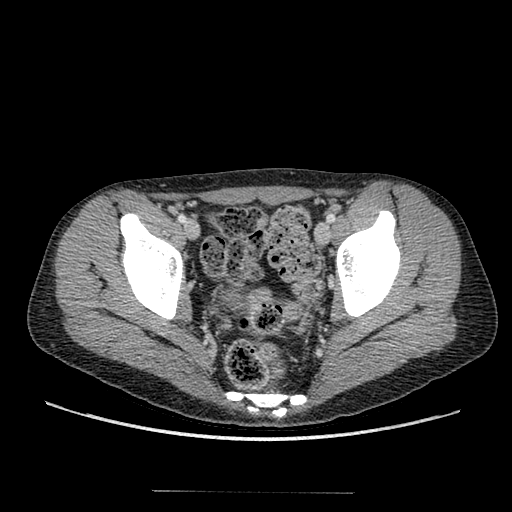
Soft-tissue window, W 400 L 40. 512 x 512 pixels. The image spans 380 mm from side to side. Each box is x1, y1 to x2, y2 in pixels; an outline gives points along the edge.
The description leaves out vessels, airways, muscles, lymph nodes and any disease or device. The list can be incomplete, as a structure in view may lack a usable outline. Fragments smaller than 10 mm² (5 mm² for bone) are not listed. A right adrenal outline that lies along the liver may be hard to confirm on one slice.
CT, axial slice, 15 y, boy, IV and oral contrast given.
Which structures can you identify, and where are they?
| Label | Position |
|---|---|
| Small intestine | outline [228, 206, 258, 207, 264, 214, 262, 236, 265, 246, 258, 261, 264, 272, 261, 279, 239, 285, 223, 283, 210, 277, 200, 263, 199, 249, 203, 239, 218, 231, 207, 216]; 23.3 cm² |
| Urinary bladder | x1=218 y1=289 x2=250 y2=312; 3.3 cm² |
| Rectum | outline [237, 339, 280, 342, 288, 346, 290, 350, 289, 366, 285, 375, 275, 386, 260, 391, 247, 391, 239, 389, 231, 383, 224, 368, 224, 356, 228, 346]; 16.0 cm² |
| Large intestine | outline [283, 203, 304, 207, 311, 219, 312, 227, 308, 236, 321, 262, 321, 269, 312, 285, 317, 298, 304, 308, 298, 318, 286, 323, 269, 337, 239, 331, 238, 316, 250, 312, 253, 302, 250, 290, 253, 288, 269, 286, 278, 298, 293, 302, 298, 300, 289, 289, 288, 282, 279, 277, 267, 261, 268, 221, 273, 210]; 33.2 cm² |
| Bones | outline [128, 213, 135, 214, 152, 235, 173, 246, 181, 256, 180, 289, 175, 314, 170, 319, 162, 317, 142, 304, 131, 289, 123, 265, 126, 247, 120, 229, 120, 220]; outline [228, 392, 238, 392, 243, 395, 272, 393, 285, 395, 287, 397, 276, 405, 260, 406, 245, 395, 239, 400, 229, 399, 226, 395]; x1=248 y1=407 x2=257 y2=411; x1=273 y1=408 x2=286 y2=416; x1=290 y1=395 x2=305 y2=405; outline [382, 210, 390, 212, 395, 221, 393, 236, 400, 252, 398, 271, 389, 291, 377, 305, 359, 316, 352, 316, 344, 307, 337, 271, 337, 251, 346, 238, 371, 227] |
| Skin surface | outline [258, 168, 387, 174, 417, 182, 442, 196, 463, 220, 493, 294, 497, 326, 487, 350, 458, 371, 380, 407, 318, 427, 252, 433, 189, 419, 141, 401, 66, 365, 35, 343, 28, 328, 30, 296, 50, 237, 73, 206, 118, 182] |